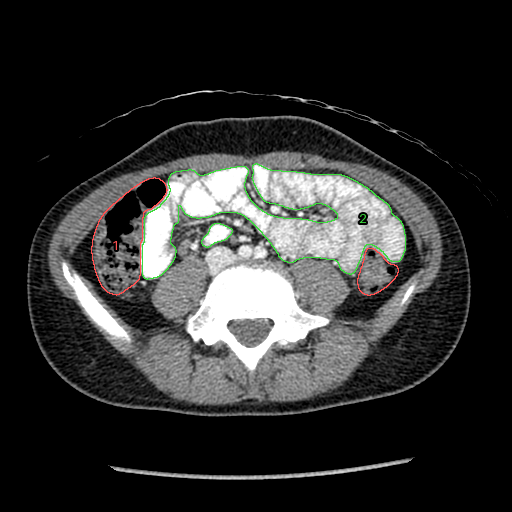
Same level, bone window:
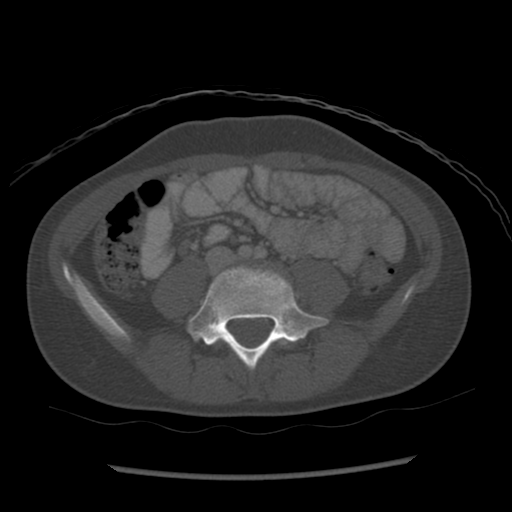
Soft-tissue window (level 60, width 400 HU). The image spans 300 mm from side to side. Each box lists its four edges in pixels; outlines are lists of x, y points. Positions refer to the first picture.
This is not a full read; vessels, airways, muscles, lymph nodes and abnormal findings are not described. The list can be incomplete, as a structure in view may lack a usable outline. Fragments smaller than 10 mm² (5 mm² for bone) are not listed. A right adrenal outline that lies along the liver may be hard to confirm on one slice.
Axial CT, 14 y, boy.
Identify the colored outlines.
1: large intestine
2: small intestine
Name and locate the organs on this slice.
Small intestine: outline (255, 163) (271, 170) (341, 174) (367, 187) (389, 205) (403, 225) (405, 250) (401, 259) (391, 261) (378, 248) (367, 244) (351, 274) (341, 270) (333, 259) (304, 257) (287, 262) (243, 215) (220, 212) (196, 218) (185, 214) (179, 205) (178, 222) (173, 226) (170, 239) (176, 250) (175, 257) (161, 275) (144, 278) (144, 217) (166, 198) (170, 190) (168, 178) (175, 171) (191, 169) (203, 175) (245, 166) (248, 169) (245, 190) (250, 199) (268, 214) (317, 222) (337, 217) (332, 209) (321, 203) (292, 209) (264, 201) (251, 177); left=201, top=223, right=232, bottom=247
Large intestine: outline (153, 177) (162, 180) (167, 190) (156, 205) (143, 213) (139, 279) (119, 294) (109, 293) (101, 286) (92, 260) (91, 246) (96, 226) (113, 203) (140, 182); left=357, top=248, right=398, bottom=295
Bones: outline (64, 264) (67, 266) (70, 276) (73, 278) (74, 275) (76, 275) (80, 279) (88, 291) (98, 301) (98, 303) (125, 331) (127, 337) (114, 336) (93, 320) (78, 299) (74, 287) (65, 278) (63, 274); outline (244, 266) (278, 273) (292, 287) (295, 302) (302, 311) (328, 320) (324, 325) (309, 329) (303, 338) (294, 342) (272, 342) (254, 368) (249, 368) (223, 340) (208, 345) (200, 337) (194, 340) (187, 329) (189, 319) (200, 308) (210, 285) (224, 275) (238, 269) (241, 271) with a hole (268, 317) (274, 321) (274, 326) (255, 347) (242, 345) (226, 327) (230, 319); left=401, top=287, right=412, bottom=303
Skin surface: outline (283, 114) (310, 117) (343, 132) (420, 179) (450, 210) (465, 244) (470, 300) (463, 332) (446, 361) (425, 380) (400, 393) (290, 415) (200, 416) (119, 407) (91, 398) (63, 380) (47, 362) (36, 342) (27, 301) (29, 251) (34, 234) (47, 212) (71, 189) (172, 126) (217, 118)